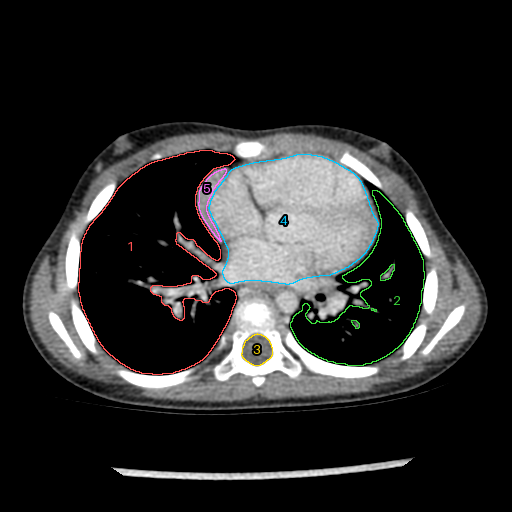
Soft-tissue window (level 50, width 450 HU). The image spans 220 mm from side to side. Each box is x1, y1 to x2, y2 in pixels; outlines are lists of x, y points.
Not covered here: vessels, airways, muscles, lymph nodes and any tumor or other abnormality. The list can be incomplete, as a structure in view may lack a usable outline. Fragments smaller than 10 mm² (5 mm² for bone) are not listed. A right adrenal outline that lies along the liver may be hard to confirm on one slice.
Axial CT, 4 y, boy, IV and oral contrast given.
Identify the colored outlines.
1: right lung
2: left lung
3: vertebral canal
4: heart
5: thymus
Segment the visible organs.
[{"structure": "right lung", "location": ["outline [199, 150, 227, 153, 235, 159, 228, 165, 214, 168, 200, 183, 195, 195, 197, 212, 217, 242, 220, 258, 211, 258, 192, 239, 179, 232, 175, 240, 216, 275, 210, 279, 193, 275, 190, 283, 153, 285, 150, 290, 161, 296, 161, 301, 180, 320, 184, 317, 184, 298, 207, 302, 215, 291, 229, 288, 235, 292, 235, 303, 219, 338, 202, 360, 173, 373, 141, 373, 120, 363, 103, 348, 82, 309, 78, 292, 82, 239, 117, 188, 132, 174, 151, 162]"], "area": "area 43.4 cm²"},
{"structure": "thymus", "location": ["outline [224, 168, 226, 169, 226, 172, 213, 189, 206, 206, 207, 213, 219, 235, 221, 240, 220, 241, 214, 235, 203, 219, 199, 210, 198, 202, 199, 190, 202, 184, 211, 174]"], "area": "area 1.3 cm²"},
{"structure": "heart", "location": ["outline [296, 154, 322, 156, 359, 178, 378, 222, 371, 244, 359, 259, 330, 275, 307, 277, 289, 284, 260, 280, 227, 282, 222, 270, 228, 249, 208, 208, 214, 191, 235, 167]"], "area": "area 31.8 cm²"},
{"structure": "vertebral canal", "location": ["x1=241 y1=333 x2=272 y2=365"]},
{"structure": "esophagus", "location": ["x1=254 y1=283 x2=279 y2=296"]},
{"structure": "left lung", "location": ["outline [372, 190, 379, 191, 398, 211, 419, 249, 424, 271, 421, 303, 409, 334, 392, 352, 363, 365, 335, 363, 304, 348, 296, 339, 290, 322, 304, 303, 310, 307, 305, 315, 312, 323, 316, 320, 333, 321, 349, 305, 369, 306, 360, 292, 371, 282, 368, 279, 347, 282, 342, 275, 358, 266, 378, 239, 381, 219]"], "area": "area 19.3 cm²"},
{"structure": "bone", "location": ["outline [50, 312, 56, 314, 60, 319, 73, 344, 81, 354, 78, 358, 74, 356, 66, 343, 53, 328, 49, 319]", "x1=65 y1=234 x2=79 y2=288", "outline [73, 303, 84, 316, 93, 335, 95, 348, 94, 352, 84, 344, 75, 328, 72, 316]", "x1=86 y1=184 x2=114 y2=221", "outline [121, 370, 149, 376, 168, 376, 185, 371, 189, 372, 182, 382, 175, 385, 161, 388, 148, 388, 136, 385, 125, 379, 119, 373]", "x1=152 y1=153 x2=162 y2=159", "outline [253, 303, 262, 304, 271, 312, 272, 328, 279, 333, 284, 349, 301, 368, 295, 377, 291, 377, 278, 369, 261, 375, 264, 380, 260, 385, 256, 385, 252, 381, 254, 377, 252, 375, 241, 372, 236, 372, 224, 380, 216, 377, 215, 368, 231, 352, 233, 336, 241, 323, 236, 312, 240, 307] with a hole [254, 332, 262, 333, 270, 341, 273, 351, 272, 356, 259, 366, 248, 363, 241, 356, 243, 341]", "x1=220 y1=336 x2=226 y2=347", "x1=237 y1=142 x2=263 y2=157", "outline [288, 333, 291, 334, 296, 343, 303, 350, 324, 362, 340, 366, 373, 367, 377, 370, 370, 375, 354, 378, 337, 377, 313, 371, 304, 363, 300, 356, 286, 343, 286, 336]", "outline [345, 153, 347, 153, 363, 164, 377, 178, 380, 183, 380, 186, 374, 184, 348, 165, 342, 163, 340, 160]", "x1=403 y1=324 x2=426 y2=359", "x1=406 y1=212 x2=430 y2=256", "outline [462, 305, 464, 307, 464, 310, 459, 321, 437, 341, 429, 352, 424, 354, 422, 352, 423, 350, 440, 330, 450, 313, 455, 308]", "x1=423 y1=269 x2=437 y2=313"]},
{"structure": "body surface (skin)", "location": ["outline [171, 122, 200, 122, 241, 129, 336, 126, 371, 136, 391, 147, 416, 173, 442, 221, 479, 277, 485, 293, 486, 315, 475, 341, 450, 368, 414, 389, 366, 401, 304, 408, 194, 414, 112, 401, 66, 380, 40, 354, 25, 323, 23, 294, 30, 268, 92, 161, 113, 141, 129, 132]"]}]